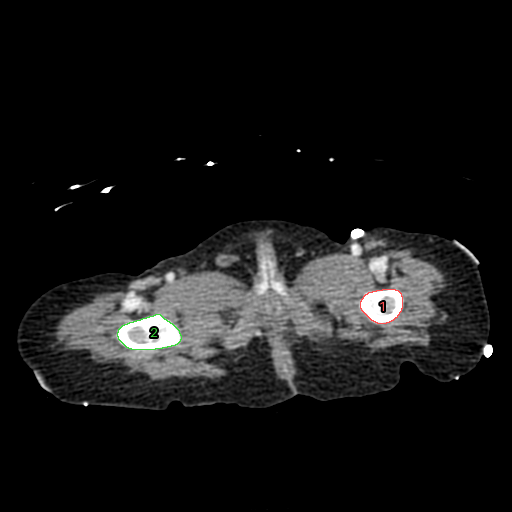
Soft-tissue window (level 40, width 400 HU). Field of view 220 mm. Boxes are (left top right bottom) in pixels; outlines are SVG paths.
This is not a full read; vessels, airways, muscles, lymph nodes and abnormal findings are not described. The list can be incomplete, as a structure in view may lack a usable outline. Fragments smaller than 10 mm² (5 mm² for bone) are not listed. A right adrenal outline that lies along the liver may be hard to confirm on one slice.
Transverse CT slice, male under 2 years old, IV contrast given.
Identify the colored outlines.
1: upper left femur
2: upper right femur
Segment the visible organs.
[{"structure": "upper right femur", "location": ["(117 314 181 349)"]},
{"structure": "upper left femur", "location": ["(360 289 402 323)"]},
{"structure": "body surface (skin)", "location": ["outline M254 220L297 223L332 236L382 227L433 234L457 242L473 256L481 276L489 317L487 351L475 366L452 379L409 371L376 393L338 399L296 398L266 407L212 404L136 409L82 405L56 397L34 376L20 351L18 331L27 310L44 293L80 278L143 270L188 250L227 226Z"]}]